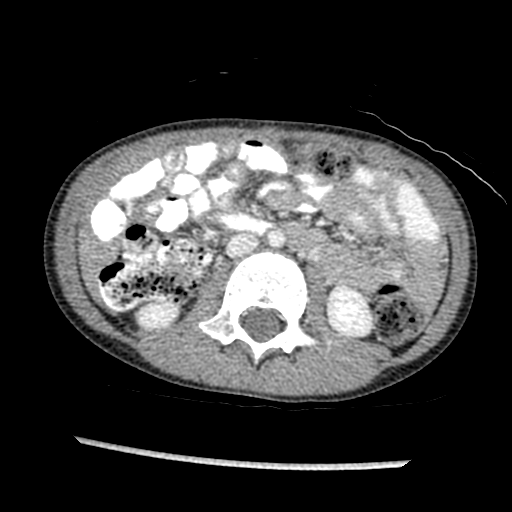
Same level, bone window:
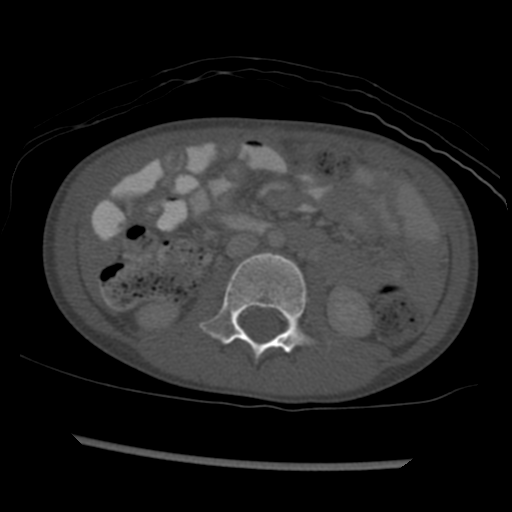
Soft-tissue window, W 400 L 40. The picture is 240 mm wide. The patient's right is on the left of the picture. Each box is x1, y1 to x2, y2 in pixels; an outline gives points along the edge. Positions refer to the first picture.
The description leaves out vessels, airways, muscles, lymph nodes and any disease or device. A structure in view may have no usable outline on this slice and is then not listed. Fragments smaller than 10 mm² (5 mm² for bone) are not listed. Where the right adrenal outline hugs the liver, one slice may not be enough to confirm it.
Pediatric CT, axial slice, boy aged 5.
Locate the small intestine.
Outline [234, 135, 255, 136, 269, 142, 315, 177, 336, 176, 356, 164, 385, 166, 406, 173, 420, 186, 434, 210, 444, 242, 443, 267, 401, 281, 389, 280, 369, 299, 354, 287, 329, 283, 314, 265, 293, 250, 278, 226, 261, 235, 239, 230, 224, 244, 194, 231, 171, 235, 144, 221, 124, 225, 107, 241, 92, 232, 89, 217, 93, 208, 104, 193, 130, 170, 170, 146].
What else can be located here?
Liver: outline [83, 225, 86, 227, 89, 237, 93, 270, 101, 297, 100, 302, 96, 301, 92, 296, 82, 276, 80, 269, 78, 236, 79, 230]
Large intestine: outline [132, 224, 144, 224, 167, 235, 196, 234, 210, 243, 213, 256, 208, 272, 193, 297, 185, 300, 155, 298, 126, 311, 116, 311, 103, 300, 94, 264, 95, 244, 108, 243, 122, 228]; outline [282, 138, 303, 138, 348, 144, 369, 150, 380, 156, 381, 160, 379, 162, 359, 160, 341, 172, 330, 175, 315, 175, 306, 171, 289, 157, 280, 144]; outline [431, 273, 438, 274, 442, 280, 442, 293, 433, 316, 420, 331, 400, 343, 387, 345, 381, 342, 374, 332, 371, 303, 386, 285, 408, 282]
Right kidney: outline [156, 300, 170, 300, 178, 305, 179, 310, 177, 316, 174, 322, 170, 325, 164, 327, 147, 327, 141, 324, 136, 318, 136, 314, 143, 306]
Left kidney: outline [337, 286, 345, 286, 356, 290, 366, 300, 372, 317, 372, 329, 368, 334, 363, 336, 350, 336, 338, 333, 331, 328, 327, 316, 326, 305, 330, 293]
Skeleton: outline [266, 252, 290, 259, 300, 270, 307, 301, 297, 323, 300, 330, 314, 342, 296, 345, 289, 352, 281, 347, 268, 348, 256, 359, 248, 343, 236, 338, 224, 344, 203, 331, 199, 324, 219, 312, 227, 283, 240, 262] with a hole [251, 305, 279, 310, 288, 322, 287, 328, 267, 342, 255, 342, 237, 321, 238, 316]
Outer skin contour: outline [200, 118, 286, 120, 346, 126, 393, 139, 437, 165, 453, 182, 467, 207, 477, 252, 473, 300, 462, 326, 448, 346, 415, 373, 370, 395, 338, 402, 284, 403, 174, 385, 121, 361, 86, 338, 57, 304, 44, 266, 46, 221, 58, 190, 72, 170, 100, 148, 153, 126]